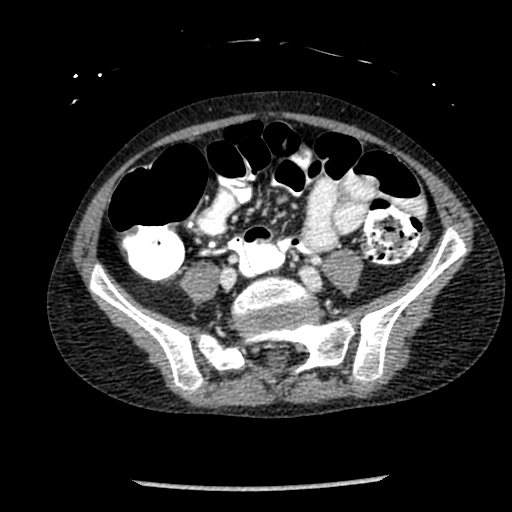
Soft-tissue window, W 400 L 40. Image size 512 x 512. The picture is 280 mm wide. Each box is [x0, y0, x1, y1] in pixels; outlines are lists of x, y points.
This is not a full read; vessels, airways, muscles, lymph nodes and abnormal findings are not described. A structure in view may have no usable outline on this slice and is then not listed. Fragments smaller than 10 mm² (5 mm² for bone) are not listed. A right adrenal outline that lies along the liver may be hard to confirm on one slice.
Transverse CT slice, girl, 9 years old.
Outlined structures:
- Large intestine: outline 179,142 189,142 202,151 210,167 209,180 192,216 173,228 183,243 184,256 180,266 167,277 151,279 138,273 124,258 108,220 107,202 123,174 149,163 163,149; outline 376,195 418,217 423,225 415,249 400,263 377,263 367,259 362,254 361,238 366,213 372,198
- Small intestine: outline 251,119 287,123 308,148 320,132 334,130 355,136 364,150 391,152 411,168 421,183 427,201 426,216 422,218 382,195 373,194 360,226 343,235 333,249 307,254 288,247 280,265 255,277 245,276 239,270 238,255 228,248 229,241 253,225 267,227 274,244 283,237 297,236 304,224 306,203 314,183 312,181 298,196 273,186 270,182 276,166 273,158 251,183 251,198 227,217 225,233 208,236 187,226 212,203 218,188 217,176 205,152 206,143 219,138 225,127
- Bones: outline 97,265 115,289 137,310 188,337 195,367 202,378 202,383 198,387 184,390 176,387 170,361 158,340 133,318 91,289 92,272; outline 203,335 212,338 223,350 235,348 241,354 244,360 243,364 237,368 232,367 226,369 218,369 209,360 200,347 200,338; outline 270,278 280,281 292,281 305,291 306,296 300,302 295,301 287,305 276,305 266,311 260,307 254,310 248,309 245,313 237,313 234,308 237,297 254,283; outline 340,320 346,320 351,325 353,333 341,361 334,365 314,366 296,371 310,356 308,348 303,343 270,337 256,340 249,339 262,333 284,329 294,330 306,324 323,326; outline 449,228 460,236 465,251 401,310 388,334 380,376 373,382 357,379 354,375 354,362 361,339 360,322 367,314 403,297 419,282 432,264
- Skin surface: outline 274,90 316,92 363,108 408,135 452,176 491,232 503,264 505,297 490,343 471,367 439,389 396,403 319,415 251,418 168,413 130,405 106,395 79,377 63,359 52,337 47,314 50,275 82,198 109,160 138,132 162,116 208,98